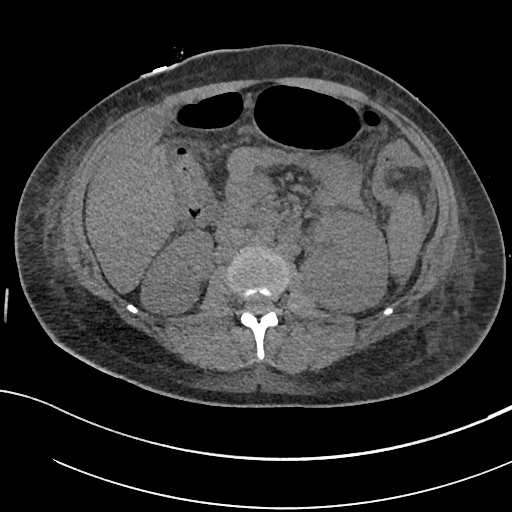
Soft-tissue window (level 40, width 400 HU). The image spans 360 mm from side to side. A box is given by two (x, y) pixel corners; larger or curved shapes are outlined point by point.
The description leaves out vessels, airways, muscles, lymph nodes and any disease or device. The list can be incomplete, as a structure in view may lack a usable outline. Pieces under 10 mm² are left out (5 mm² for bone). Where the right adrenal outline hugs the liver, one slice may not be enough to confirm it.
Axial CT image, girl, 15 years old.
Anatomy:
- Liver: outline (165, 110) (172, 113) (161, 132) (159, 150) (177, 201) (177, 220) (132, 289) (120, 293) (106, 277) (88, 237) (85, 221) (88, 190) (96, 167) (108, 148) (129, 128); area 55.1 cm²
- Right kidney: outline (191, 230) (206, 231) (211, 236) (213, 244) (212, 264) (199, 298) (183, 314) (153, 313) (142, 306) (142, 278) (151, 263) (171, 241); area 22.3 cm²
- Large bowel: outline (234, 90) (243, 95) (241, 118) (226, 128) (191, 137) (193, 148) (219, 198) (219, 211) (207, 226) (189, 227) (176, 232) (180, 206) (162, 152) (162, 134) (177, 106); (363, 110)-(384, 130); outline (396, 138) (404, 139) (409, 147) (423, 160) (424, 166) (401, 166) (396, 167) (387, 173) (384, 180) (395, 190) (397, 194) (391, 205) (385, 207) (378, 201) (372, 192) (372, 176) (374, 165) (381, 149) (386, 143); area 40.0 cm²
- Small bowel: outline (243, 146) (272, 147) (312, 155) (335, 153) (351, 156) (361, 168) (359, 192) (365, 209) (320, 209) (314, 201) (316, 177) (301, 165) (280, 164) (262, 171) (274, 181) (275, 189) (248, 210) (238, 214) (229, 213) (225, 203) (228, 158) (234, 149); area 28.9 cm²
- Vertebral canal: (246, 295)-(272, 314)
- Stomach: outline (273, 83) (317, 90) (350, 103) (362, 118) (359, 137) (344, 147) (325, 152) (293, 150) (268, 141) (253, 123) (252, 106) (258, 92); area 29.6 cm²
- Left kidney: outline (334, 209) (349, 210) (368, 218) (377, 225) (385, 240) (387, 290) (383, 301) (370, 310) (359, 313) (332, 311) (313, 301) (303, 286) (300, 265) (304, 251) (300, 238) (319, 215); area 38.1 cm²
- Spleen: (388, 186)-(421, 283); area 12.1 cm²
- Bone: (128, 305)-(136, 312); (230, 250)-(287, 300); outline (270, 312) (273, 312) (276, 315) (277, 323) (273, 326) (268, 326) (265, 329) (263, 335) (263, 357) (260, 358) (258, 357) (257, 353) (257, 344) (253, 330) (241, 321) (241, 317) (244, 313) (250, 313) (259, 323) (262, 317); (384, 308)-(391, 315)
- Body surface (skin): outline (268, 44) (298, 44) (328, 50) (366, 64) (394, 80) (420, 100) (449, 131) (487, 193) (507, 256) (505, 285) (497, 314) (471, 356) (452, 373) (420, 391) (342, 407) (222, 407) (165, 397) (113, 377) (61, 347) (48, 336) (22, 290) (14, 251) (16, 214) (24, 187) (46, 151) (83, 114) (137, 78) (153, 76) (204, 52)